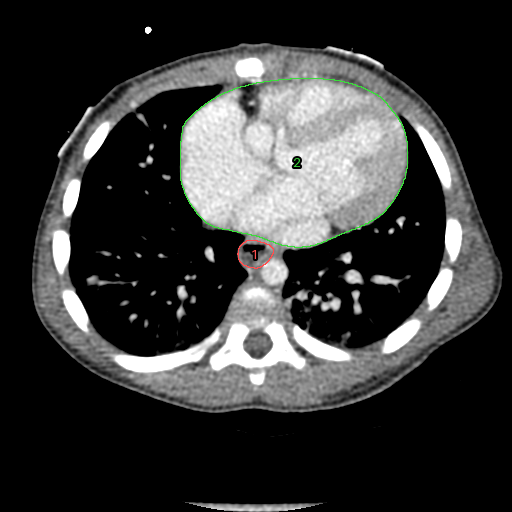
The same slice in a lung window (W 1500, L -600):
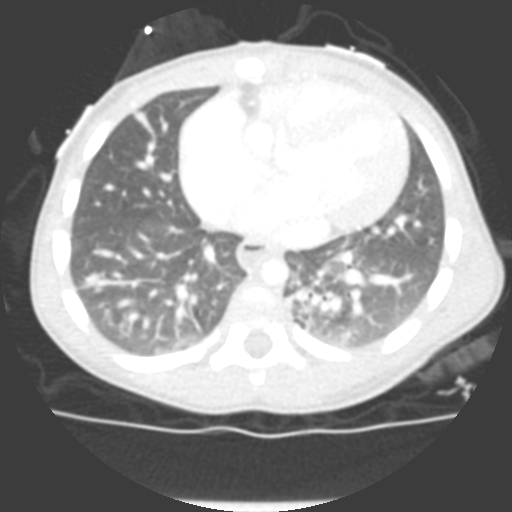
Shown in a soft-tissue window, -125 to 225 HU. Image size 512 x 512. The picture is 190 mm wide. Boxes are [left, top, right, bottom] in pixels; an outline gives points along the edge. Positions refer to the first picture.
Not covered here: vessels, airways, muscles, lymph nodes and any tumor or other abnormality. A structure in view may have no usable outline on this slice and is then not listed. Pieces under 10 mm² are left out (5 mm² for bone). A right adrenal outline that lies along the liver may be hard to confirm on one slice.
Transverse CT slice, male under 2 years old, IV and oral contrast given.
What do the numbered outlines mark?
1: esophagus
2: heart
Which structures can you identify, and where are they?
Spinal canal: [243, 331, 271, 356]
Right lung: outline 211,86 216,86 217,92 185,119 179,131 179,183 202,228 209,232 230,232 241,238 235,256 245,276 233,290 219,322 204,336 179,339 170,347 157,348 150,354 130,352 109,340 95,326 70,273 71,226 84,174 109,134 126,116 132,114 146,125 146,117 140,108 152,98 164,92 with a hole 150,143 154,145 151,151 154,162 141,168 137,164 145,159 with a hole 206,244 214,249 216,260 213,263 203,256 with a hole 92,273 105,279 115,279 114,275 118,273 125,283 100,289 87,286 85,279 with a hole 187,273 196,275 187,287 197,300 188,315 178,323 174,317 175,306 168,305 166,301 175,301 175,286 184,280
Left lung: outline 406,125 421,141 443,195 445,229 437,273 418,305 384,336 354,345 345,333 322,335 297,320 296,306 304,313 315,308 321,312 335,312 340,308 341,300 331,292 319,294 305,287 285,295 284,286 290,272 284,254 289,250 312,248 342,234 360,230 390,207 407,174 with a hole 345,251 352,253 352,266 365,276 381,274 395,280 391,284 369,283 361,287 361,309 358,313 354,311 351,299 354,287 339,277 344,269 339,256
Heart: outline 290,78 340,80 377,94 398,117 407,141 405,178 386,210 364,225 306,247 281,245 206,223 189,203 180,180 182,126 196,110 234,88
Esophagus: [237, 240, 273, 268]
Bones: [52, 231, 69, 272]; [63, 180, 79, 215]; [63, 290, 87, 330]; [84, 123, 108, 157]; outline 204,345 206,345 199,356 188,357 171,368 155,372 134,371 124,367 117,360 117,358 120,356 155,357 175,354 188,355; outline 272,323 279,324 282,327 293,351 298,357 304,360 302,367 298,368 292,363 282,360 270,365 250,367 232,362 217,370 211,366 210,359 224,346 230,329 235,324 242,324 248,328 248,332 242,342 244,351 252,359 256,361 261,360 273,346 273,342 265,330 266,326; [236, 58, 262, 76]; [251, 372, 264, 381]; outline 295,326 297,326 312,338 343,352 346,355 346,357 342,360 332,360 316,356 296,340 293,332; [384, 321, 418, 352]; [418, 127, 450, 186]; [428, 269, 451, 308]; [445, 220, 461, 259]
Skin surface: outline 246,43 351,50 377,61 409,85 432,108 448,131 497,254 501,279 489,310 408,375 383,391 350,405 314,412 213,413 164,403 108,381 76,361 45,328 34,304 32,257 38,222 62,147 83,115 111,89 142,72 192,54